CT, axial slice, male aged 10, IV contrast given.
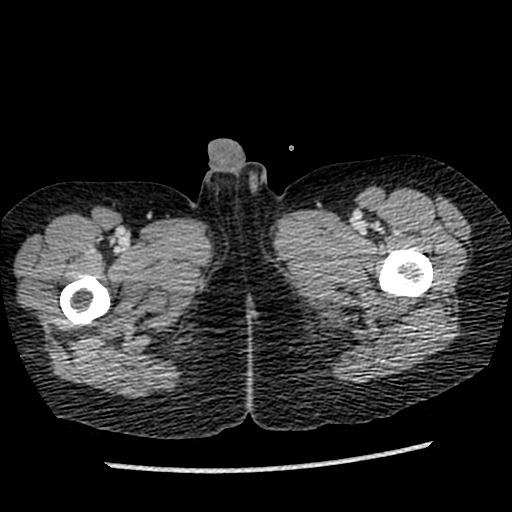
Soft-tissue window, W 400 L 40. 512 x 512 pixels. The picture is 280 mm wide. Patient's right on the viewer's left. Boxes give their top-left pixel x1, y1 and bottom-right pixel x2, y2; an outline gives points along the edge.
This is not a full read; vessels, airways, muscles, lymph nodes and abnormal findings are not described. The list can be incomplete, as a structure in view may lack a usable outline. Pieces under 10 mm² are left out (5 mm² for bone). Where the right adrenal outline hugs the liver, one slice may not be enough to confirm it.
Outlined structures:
The gonad (testis) is at x1=249 y1=169 x2=257 y2=192. Skeleton: x1=60 y1=275 x2=110 y2=324; x1=379 y1=248 x2=433 y2=296. The outer skin contour is at outline [218, 140, 235, 142, 262, 167, 277, 187, 286, 186, 329, 164, 396, 154, 433, 158, 476, 184, 510, 220, 511, 239, 510, 299, 485, 365, 459, 385, 385, 419, 302, 433, 275, 431, 243, 423, 198, 441, 171, 442, 94, 429, 64, 419, 54, 412, 22, 359, 1, 298, 1, 218, 27, 195, 59, 182, 144, 181, 192, 193, 205, 174, 210, 147].